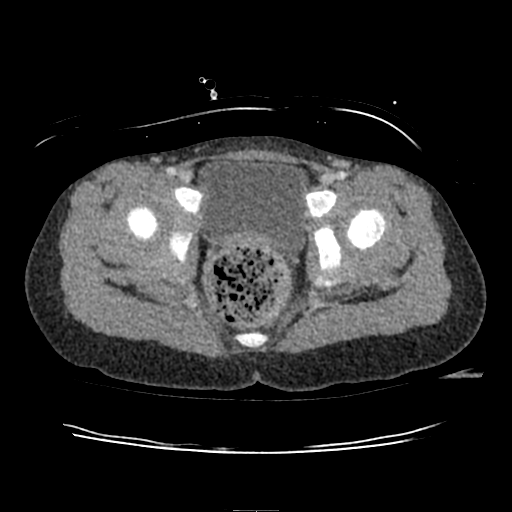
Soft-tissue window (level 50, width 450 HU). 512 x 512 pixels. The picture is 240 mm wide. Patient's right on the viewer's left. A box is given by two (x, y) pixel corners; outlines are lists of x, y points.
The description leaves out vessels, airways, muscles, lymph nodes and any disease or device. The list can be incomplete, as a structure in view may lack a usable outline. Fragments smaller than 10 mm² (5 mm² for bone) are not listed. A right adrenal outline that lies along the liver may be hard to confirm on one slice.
CT, axial slice, female aged 3, IV contrast given.
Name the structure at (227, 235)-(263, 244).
Uterus with cervix.
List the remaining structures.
- Bladder: outline (215, 161) (276, 163) (306, 172) (306, 213) (303, 240) (298, 249) (283, 249) (254, 233) (236, 235) (221, 243) (208, 241) (203, 236) (205, 198) (198, 176) (205, 164)
- Rectum: outline (244, 243) (272, 249) (282, 257) (291, 273) (291, 288) (281, 310) (269, 321) (252, 328) (234, 327) (217, 315) (208, 301) (202, 277) (204, 265) (214, 253)
- Head of the right femur: outline (135, 207) (147, 208) (155, 218) (155, 229) (152, 234) (148, 237) (141, 237) (135, 234) (129, 225) (128, 214)
- Head of the left femur: outline (368, 210) (376, 211) (383, 217) (384, 228) (381, 236) (375, 243) (368, 247) (360, 248) (350, 241) (347, 235) (347, 231) (353, 218) (359, 213)
- Remaining bones: (170, 234)-(190, 260); outline (178, 188) (189, 188) (197, 191) (201, 195) (197, 210) (195, 212) (187, 211) (180, 204) (175, 196) (175, 191); (238, 334)-(265, 345); outline (324, 190) (330, 191) (335, 195) (335, 202) (326, 213) (320, 216) (312, 215) (308, 206) (306, 196) (312, 192) (321, 192); outline (325, 227) (328, 227) (333, 233) (339, 246) (340, 258) (338, 265) (331, 268) (323, 269) (320, 265) (320, 255) (314, 238) (314, 234) (316, 231)
- Body surface (skin): outline (232, 136) (278, 136) (346, 156) (385, 162) (419, 176) (435, 188) (466, 238) (485, 285) (483, 317) (468, 344) (450, 360) (428, 369) (382, 381) (309, 392) (287, 392) (262, 386) (221, 392) (151, 387) (108, 377) (61, 356) (34, 320) (24, 282) (32, 247) (60, 195) (78, 178) (112, 160)